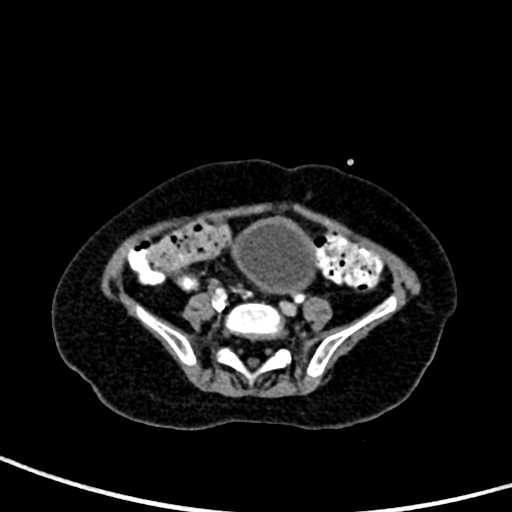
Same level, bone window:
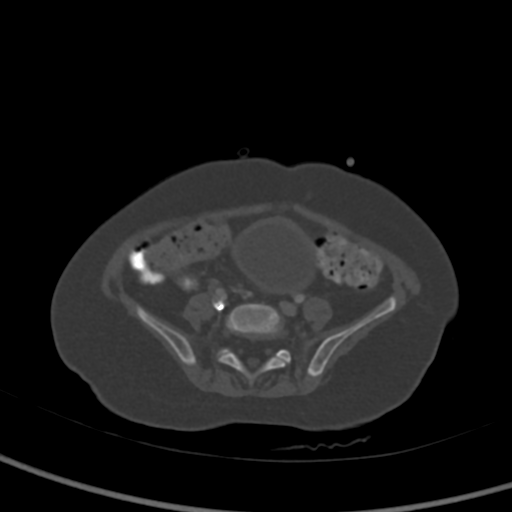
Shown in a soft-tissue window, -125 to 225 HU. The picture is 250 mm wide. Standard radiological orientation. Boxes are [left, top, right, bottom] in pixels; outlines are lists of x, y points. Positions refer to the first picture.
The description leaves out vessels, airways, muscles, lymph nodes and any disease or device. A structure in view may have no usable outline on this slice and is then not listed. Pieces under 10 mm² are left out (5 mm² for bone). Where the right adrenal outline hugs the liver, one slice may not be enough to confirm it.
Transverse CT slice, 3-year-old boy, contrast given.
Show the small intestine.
At [170, 269, 200, 292]; 1.2 cm².
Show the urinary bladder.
Outline 268,217 284,217 294,222 313,247 313,277 304,287 291,293 275,294 261,289 244,273 233,256 232,247 239,234 256,221; 11.7 cm².
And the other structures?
- Large intestine: outline 214,215 223,215 229,224 231,243 223,253 209,259 193,261 180,269 165,273 164,280 156,284 145,285 138,280 127,257 134,245 147,238 151,240 153,246 178,228; outline 333,230 337,230 348,239 365,246 382,259 384,264 374,289 359,291 351,285 337,284 320,272 313,239 322,233; 16.7 cm²
- Bones: outline 138,307 141,308 160,324 184,337 195,358 195,362 193,364 188,364 182,361 169,342 159,332 142,320 137,313; outline 224,349 227,349 234,354 250,377 231,365 224,363 218,359 220,356 220,351; [227, 304, 279, 333]; [260, 349, 290, 371]; outline 391,297 393,297 396,302 395,307 391,311 372,319 345,337 333,350 320,374 312,376 308,373 308,367 316,351 326,338 346,330 362,321 372,314 377,307 383,305
- Skin surface: outline 247,157 283,164 328,164 355,172 382,186 407,205 431,230 449,260 457,299 429,366 406,399 366,423 325,431 269,423 232,423 200,430 146,425 122,417 105,406 58,351 51,321 54,293 64,270 85,241 113,215 167,178 200,164